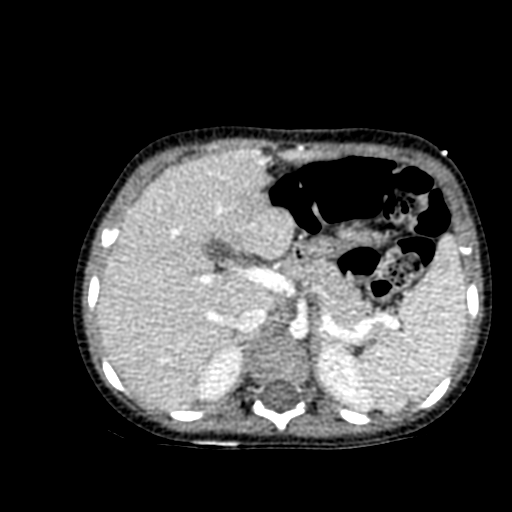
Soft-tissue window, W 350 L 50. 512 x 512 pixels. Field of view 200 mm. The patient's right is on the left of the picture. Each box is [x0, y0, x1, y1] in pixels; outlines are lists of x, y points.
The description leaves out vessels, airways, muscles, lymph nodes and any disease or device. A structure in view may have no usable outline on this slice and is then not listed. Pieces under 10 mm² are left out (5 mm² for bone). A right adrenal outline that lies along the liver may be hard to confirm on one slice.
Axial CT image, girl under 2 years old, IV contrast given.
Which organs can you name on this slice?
Liver, right kidney, gallbladder, spinal canal, large intestine, duodenum, pancreas, stomach, left kidney, small intestine and spleen.
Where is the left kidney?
Outline 331,343 340,344 354,356 374,401 374,406 371,410 360,411 343,404 335,399 322,385 317,373 316,363 322,348.
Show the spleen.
Outline 446,233 455,240 465,293 465,327 457,354 446,374 428,395 394,412 385,413 380,409 361,367 360,355 369,345 399,328 401,304 427,272 439,240.
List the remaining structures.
Liver: outline 238,150 262,151 267,156 268,201 286,210 294,223 289,245 273,261 242,250 229,237 219,233 203,235 198,239 196,248 209,264 236,272 268,290 275,304 269,312 246,317 233,335 211,352 197,376 190,406 180,409 163,407 133,390 108,357 99,316 103,275 132,206 151,181 186,161
Right kidney: outline 227,345 234,345 241,351 242,365 239,377 233,386 221,398 215,401 201,401 198,398 198,385 202,373 212,355 217,350
Gallbladder: outline 211,235 223,237 232,242 242,253 245,260 244,263 236,267 226,267 216,265 207,260 199,250 199,242 202,238
Spinal canal: outline 280,379 290,382 294,388 294,397 292,402 290,405 282,409 270,405 265,396 265,390 267,385 274,380
Large intestine: outline 349,155 380,156 423,169 440,186 451,211 451,225 437,238 426,270 403,292 382,303 368,298 366,286 382,266 393,243 407,233 404,227 382,220 362,220 331,225 316,235 300,237 290,210 270,199 269,187 283,172
Duodenum: [284, 243, 307, 268]
Pancreas: outline 316,260 325,260 334,265 344,279 358,293 368,309 367,316 364,320 348,326 340,325 334,321 321,285 313,277 304,274 304,266; [365, 322, 391, 340]
Stomach: outline 345,227 357,227 373,230 379,234 381,240 378,243 363,242 347,247 342,247 333,252 318,257 312,256 306,252 305,243 310,238 319,235 326,235 337,238 338,236 335,232 336,230
Small intestine: outline 357,246 369,246 377,250 381,255 381,260 375,271 368,278 363,281 353,282 350,281 340,270 336,263 336,258 342,252
Bones: [88, 276, 99, 307]; [102, 229, 118, 246]; [103, 361, 123, 389]; [171, 410, 201, 421]; outline 274,338 292,340 307,352 309,368 305,384 315,392 311,401 303,403 303,412 290,418 281,429 270,419 257,414 254,411 254,404 259,401 265,409 282,414 294,409 302,401 299,397 300,391 296,391 292,387 289,379 269,382 258,395 252,396 246,390 247,383 252,377 257,348 263,342; [340, 409, 368, 424]; [421, 378, 449, 407]; [466, 285, 478, 315]
Skin surface: outline 214,125 277,128 363,126 411,132 439,147 462,173 475,201 489,249 493,286 491,327 482,358 465,391 443,415 415,436 375,446 339,450 179,447 126,420 96,389 80,357 71,315 74,271 86,230 124,166 141,148 172,132